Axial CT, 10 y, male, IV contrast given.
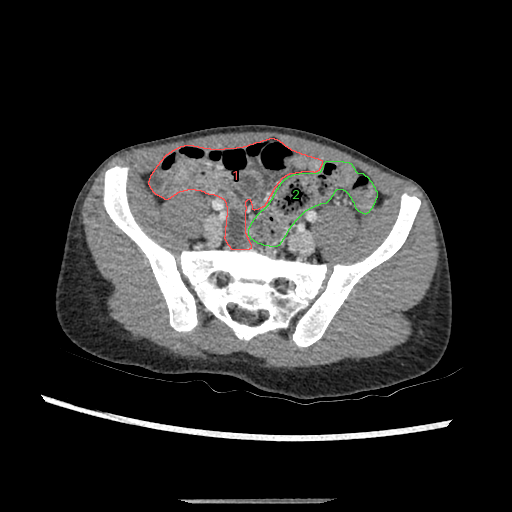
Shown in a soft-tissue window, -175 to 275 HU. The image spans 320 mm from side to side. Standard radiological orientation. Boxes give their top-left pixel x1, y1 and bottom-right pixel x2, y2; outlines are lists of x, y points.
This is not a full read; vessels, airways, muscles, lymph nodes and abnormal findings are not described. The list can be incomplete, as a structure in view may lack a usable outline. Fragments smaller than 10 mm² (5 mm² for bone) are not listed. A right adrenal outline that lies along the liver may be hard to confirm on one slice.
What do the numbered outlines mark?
1: small intestine
2: large intestine
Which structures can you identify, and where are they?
The small intestine is at outline [269, 138, 318, 158, 322, 164, 315, 172, 302, 171, 283, 177, 265, 205, 258, 209, 252, 209, 249, 199, 245, 202, 245, 232, 251, 244, 249, 249, 231, 249, 227, 244, 224, 238, 227, 207, 222, 198, 188, 189, 164, 199, 155, 194, 148, 184, 150, 175, 163, 157, 180, 146, 235, 148]. Large intestine at outline [325, 161, 349, 162, 358, 173, 369, 178, 377, 191, 377, 197, 369, 212, 365, 214, 358, 211, 349, 195, 344, 190, 337, 189, 326, 203, 306, 210, 290, 227, 279, 245, 263, 245, 251, 239, 248, 235, 251, 222, 268, 204, 280, 183, 293, 174, 317, 173]. The skeleton is at outline [116, 166, 127, 168, 126, 198, 135, 222, 152, 241, 174, 257, 180, 278, 193, 297, 197, 323, 189, 331, 178, 331, 170, 324, 169, 310, 149, 260, 106, 211, 105, 173]; outline [208, 250, 251, 250, 275, 260, 324, 264, 327, 269, 317, 293, 289, 318, 285, 327, 268, 330, 246, 340, 239, 338, 206, 307, 182, 271, 180, 256, 183, 251] with a hole [220, 269, 229, 272, 235, 280, 220, 289, 207, 278] with a hole [280, 276, 295, 282, 294, 294, 281, 295, 269, 286, 274, 277] with a hole [230, 301, 252, 310, 266, 309, 270, 316, 259, 326, 240, 324, 226, 310]; outline [403, 194, 415, 196, 420, 201, 405, 241, 393, 255, 372, 268, 354, 284, 319, 339, 308, 346, 299, 346, 292, 338, 296, 326, 325, 291, 333, 267, 338, 264, 352, 265, 363, 261, 383, 243, 397, 219]. The outer skin contour is at outline [239, 125, 292, 128, 329, 138, 402, 174, 424, 191, 441, 227, 451, 286, 449, 338, 441, 357, 430, 370, 415, 379, 384, 389, 341, 397, 298, 399, 262, 391, 227, 375, 160, 374, 112, 363, 87, 353, 68, 337, 56, 313, 56, 285, 72, 210, 91, 175, 106, 159, 124, 148, 198, 130].